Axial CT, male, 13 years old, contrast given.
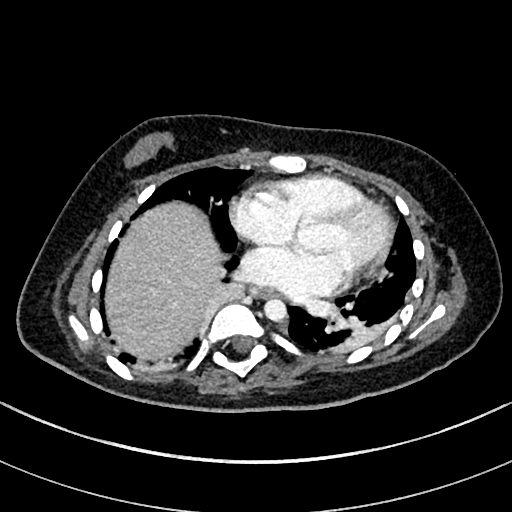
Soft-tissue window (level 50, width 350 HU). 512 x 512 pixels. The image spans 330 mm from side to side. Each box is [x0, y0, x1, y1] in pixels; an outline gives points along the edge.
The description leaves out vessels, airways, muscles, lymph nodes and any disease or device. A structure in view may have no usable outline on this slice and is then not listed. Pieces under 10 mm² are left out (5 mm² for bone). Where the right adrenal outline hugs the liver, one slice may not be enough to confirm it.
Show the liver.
Outline 169,203 187,204 204,214 220,254 219,276 189,341 171,353 142,357 123,348 112,334 106,312 106,288 114,258 128,231 148,212.
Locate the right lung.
Outline 209,168 242,170 245,172 244,177 232,189 227,200 225,201 221,197 217,199 211,194 205,205 177,197 170,197 149,206 146,204 153,194 168,181 183,174; outline 224,205 227,208 227,218 235,234 236,240 235,245 231,250 227,250 224,248 222,241 218,235 213,218 214,210.
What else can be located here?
Heart: outline 300,172 328,173 363,184 381,195 395,213 391,244 379,267 357,286 336,295 301,297 261,279 252,269 232,224 230,201 243,185 263,176
Spinal canal: [232, 335, 252, 353]
Esophagus: [258, 288, 279, 298]
Left lung: outline 295,306 303,309 314,317 324,320 324,331 326,333 329,334 332,332 343,331 346,334 341,341 334,345 317,350 305,348 294,341 288,332 290,322 289,310; outline 401,222 408,228 411,235 415,258 415,277 405,293 401,306 383,321 369,324 351,313 353,308 351,301 341,303 339,300 346,296 356,296 361,291 381,283 390,275 387,261 392,253 396,231
Bones: [70, 316, 87, 339]; [90, 309, 101, 333]; [92, 270, 101, 291]; outline 108,356 115,358 123,364 127,368 131,378 126,379 116,373 107,362; [108, 221, 121, 241]; [138, 185, 154, 202]; [188, 340, 207, 369]; [209, 304, 263, 341]; outline 257,345 262,345 265,348 266,354 243,376 217,363 213,356 216,352 219,352 229,362 242,362 248,360 251,357 251,352; [270, 156, 305, 172]; [275, 336, 298, 353]; [348, 346, 372, 362]; [385, 325, 400, 344]; [396, 196, 408, 214]; [400, 305, 413, 325]; outline 439,305 442,305 445,308 444,314 441,317 427,323 413,337 410,337 410,335 413,332 429,319 433,311; [412, 279, 423, 296]; [414, 240, 424, 258]
Skin surface: outline 180,114 216,114 289,126 369,132 400,140 432,156 456,176 495,246 501,270 502,297 490,326 467,352 412,385 347,405 313,411 226,414 148,405 97,389 39,359 20,339 16,312 28,273 61,210 92,165 120,137 151,118